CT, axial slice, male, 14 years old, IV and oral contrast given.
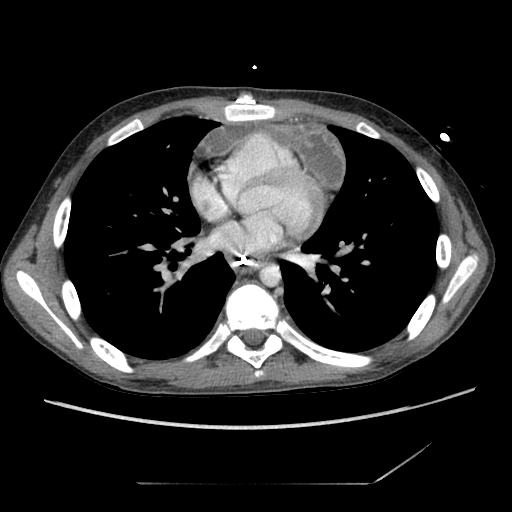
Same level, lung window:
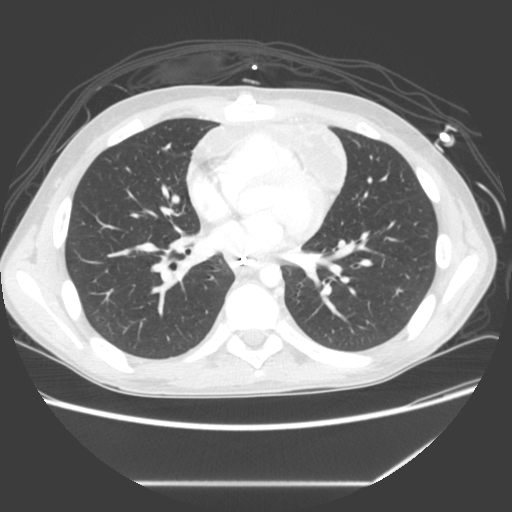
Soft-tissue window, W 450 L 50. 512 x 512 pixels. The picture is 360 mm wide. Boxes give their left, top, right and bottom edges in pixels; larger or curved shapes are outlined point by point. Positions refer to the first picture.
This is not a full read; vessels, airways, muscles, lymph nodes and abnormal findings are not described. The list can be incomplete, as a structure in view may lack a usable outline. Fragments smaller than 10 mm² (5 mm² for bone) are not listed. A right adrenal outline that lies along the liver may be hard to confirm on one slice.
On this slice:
Spinal canal: left=243, top=329, right=262, bottom=344. The right lung is at outline (172, 118) (198, 118) (216, 125) (192, 149) (185, 176) (189, 200) (199, 219) (199, 230) (194, 235) (185, 235) (175, 225) (173, 228) (180, 237) (163, 250) (161, 260) (151, 267) (163, 281) (151, 289) (153, 293) (159, 293) (157, 310) (162, 312) (164, 294) (170, 287) (180, 282) (190, 268) (215, 254) (223, 257) (235, 278) (211, 328) (194, 347) (173, 357) (150, 359) (123, 351) (88, 322) (76, 286) (66, 269) (64, 244) (74, 191) (92, 161) (103, 150) with a hole (163, 185) (168, 189) (167, 198) (161, 192) with a hole (174, 194) (180, 199) (176, 204) (171, 201) with a hole (162, 206) (170, 207) (174, 212) (167, 216) (160, 209) with a hole (146, 241) (158, 249) (144, 252) (135, 248) with a hole (123, 249) (129, 251) (119, 256) (108, 255); left=168, top=251, right=182, bottom=264; 127.9 cm². Left lung at outline (335, 126) (393, 147) (411, 167) (431, 201) (437, 219) (435, 274) (427, 292) (400, 331) (386, 341) (360, 351) (333, 349) (315, 341) (298, 326) (284, 302) (282, 265) (298, 266) (317, 286) (320, 281) (316, 269) (319, 265) (326, 266) (345, 284) (350, 279) (341, 274) (342, 268) (333, 261) (355, 249) (367, 249) (364, 245) (368, 236) (366, 231) (359, 238) (360, 243) (353, 239) (349, 242) (339, 240) (337, 249) (326, 257) (323, 253) (302, 248) (320, 228) (344, 185) (346, 152) (332, 130) with a hole (363, 259) (372, 264) (361, 266) (359, 263) with a hole (322, 281) (330, 283) (332, 291) (328, 298) (340, 316) (319, 295); 103.8 cm². The heart is at outline (255, 132) (265, 133) (286, 146) (324, 192) (324, 210) (314, 231) (303, 242) (278, 256) (210, 248) (205, 239) (212, 226) (198, 211) (190, 195) (189, 179) (193, 171) (212, 170); 58.3 cm². Thymus: outline (261, 122) (314, 122) (326, 127) (335, 135) (343, 150) (345, 165) (341, 183) (335, 188) (328, 187) (306, 167) (289, 145) (261, 129) (248, 132) (219, 155) (204, 158) (194, 154) (198, 144) (212, 130) (220, 126); 20.6 cm². The esophagus is at left=229, top=253, right=259, bottom=276; 2.9 cm². Bones: outline (19, 271) (27, 274) (35, 282) (43, 300) (50, 311) (70, 330) (81, 344) (81, 347) (78, 347) (75, 344) (38, 301) (28, 295) (22, 289) (16, 276); left=53, top=198, right=70, bottom=246; left=62, top=281, right=80, bottom=318; outline (93, 338) (103, 340) (120, 351) (123, 354) (125, 361) (131, 369) (131, 371) (122, 371) (104, 361) (94, 351) (91, 346) (91, 340); outline (136, 119) (139, 120) (143, 126) (141, 129) (114, 143) (109, 145) (107, 144) (108, 139) (113, 131); outline (247, 284) (252, 284) (267, 293) (275, 302) (276, 326) (284, 321) (302, 337) (318, 346) (366, 357) (369, 361) (358, 367) (337, 366) (318, 361) (283, 337) (274, 327) (233, 329) (213, 351) (197, 359) (187, 360) (211, 339) (220, 324) (230, 327) (226, 312) (228, 299) (234, 291); left=224, top=103, right=274, bottom=122; outline (272, 334) (280, 339) (281, 347) (270, 354) (258, 368) (228, 349) (229, 340) (233, 336) (237, 336) (243, 343) (246, 350) (260, 351) (264, 348) (267, 339); outline (359, 122) (365, 122) (378, 134) (378, 136) (374, 137) (357, 131) (355, 126); outline (431, 295) (434, 298) (434, 307) (432, 312) (419, 333) (410, 339) (408, 325) (423, 301); outline (418, 169) (423, 170) (435, 184) (439, 195) (437, 201) (433, 200) (424, 189) (418, 177); left=436, top=235, right=451, bottom=267; outline (470, 256) (476, 257) (475, 267) (450, 298) (445, 302) (443, 300) (450, 285) (450, 282) (460, 264). Skin surface: outline (180, 86) (249, 86) (348, 94) (388, 110) (435, 144) (468, 189) (494, 254) (489, 283) (457, 330) (417, 363) (376, 383) (227, 397) (129, 393) (85, 377) (33, 338) (15, 319) (2, 297) (1, 254) (56, 161) (87, 124) (124, 100).